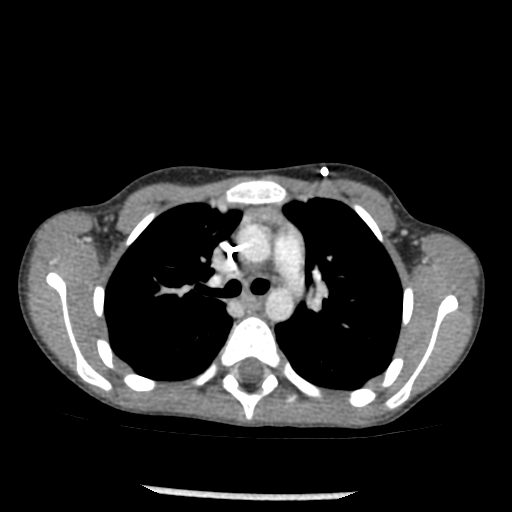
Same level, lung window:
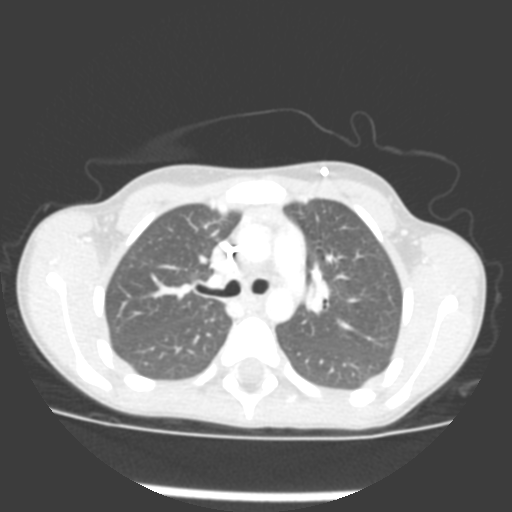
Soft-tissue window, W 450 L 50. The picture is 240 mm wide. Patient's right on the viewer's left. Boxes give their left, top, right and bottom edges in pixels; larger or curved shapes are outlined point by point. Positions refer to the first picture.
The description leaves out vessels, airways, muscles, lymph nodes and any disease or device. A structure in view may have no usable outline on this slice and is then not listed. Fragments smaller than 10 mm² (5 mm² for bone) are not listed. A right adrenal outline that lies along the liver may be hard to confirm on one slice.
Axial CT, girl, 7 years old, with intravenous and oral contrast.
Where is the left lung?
Outline (313, 198) (335, 200) (349, 207) (385, 249) (401, 285) (401, 320) (390, 361) (383, 371) (355, 389) (324, 387) (307, 380) (293, 368) (276, 339) (276, 325) (287, 320) (299, 304) (318, 312) (330, 294) (317, 266) (310, 271) (310, 283) (306, 282) (304, 236) (284, 212) (284, 207) (290, 202) (305, 203); area 36.0 cm².
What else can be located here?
- Right lung: outline (192, 203) (206, 204) (222, 214) (234, 210) (241, 215) (231, 233) (211, 252) (211, 273) (203, 282) (225, 305) (231, 326) (222, 346) (201, 372) (184, 379) (152, 379) (138, 373) (113, 350) (104, 311) (106, 287) (122, 256) (158, 216) (177, 206) with a hole (185, 283) (194, 287) (180, 297) (161, 291) (164, 287) (176, 288); area 36.6 cm²
- Vertebral canal: left=238, top=357, right=263, bottom=385
- Esophagus: left=244, top=294, right=262, bottom=309
- Bone: outline (51, 272) (57, 274) (65, 283) (65, 301) (67, 313) (71, 330) (78, 349) (85, 361) (92, 369) (109, 383) (111, 387) (108, 390) (86, 381) (76, 369) (76, 356) (64, 321) (60, 295) (57, 290) (46, 281) (47, 275); left=93, top=286, right=103, bottom=315; left=97, top=340, right=112, bottom=367; left=124, top=374, right=154, bottom=391; outline (151, 213) (153, 213) (154, 215) (151, 220) (138, 235) (130, 243) (127, 244) (126, 242) (134, 228) (147, 215); left=196, top=365, right=215, bottom=384; left=222, top=317, right=279, bottom=366; outline (229, 374) (232, 374) (235, 378) (238, 384) (237, 388) (248, 395) (261, 394) (263, 391) (262, 384) (270, 374) (275, 377) (277, 384) (256, 402) (253, 407) (252, 415) (250, 418) (248, 418) (245, 414) (244, 407) (241, 402) (224, 387) (223, 380); left=226, top=181, right=285, bottom=203; outline (286, 364) (288, 364) (300, 378) (315, 387) (319, 394) (315, 396) (309, 395) (293, 383) (284, 373); left=350, top=389, right=375, bottom=406; outline (357, 205) (364, 209) (375, 222) (380, 231) (382, 237) (381, 239) (378, 238) (368, 224) (356, 211) (355, 206); left=382, top=358, right=402, bottom=386; outline (448, 295) (453, 295) (455, 297) (457, 300) (457, 307) (453, 311) (447, 313) (440, 322) (433, 348) (422, 368) (415, 377) (407, 398) (398, 405) (391, 408) (389, 407) (386, 404) (386, 402) (405, 385) (422, 360) (432, 336) (432, 332) (437, 318) (438, 308) (442, 301); left=403, top=288, right=413, bottom=323
- Body surface (skin): outline (312, 163) (347, 164) (375, 175) (417, 218) (461, 239) (481, 266) (483, 308) (469, 351) (443, 383) (397, 419) (366, 429) (244, 428) (196, 419) (129, 413) (99, 401) (74, 384) (36, 343) (22, 314) (18, 277) (28, 242) (51, 216) (69, 208) (105, 200) (136, 179) (164, 168) (202, 166) (251, 170)